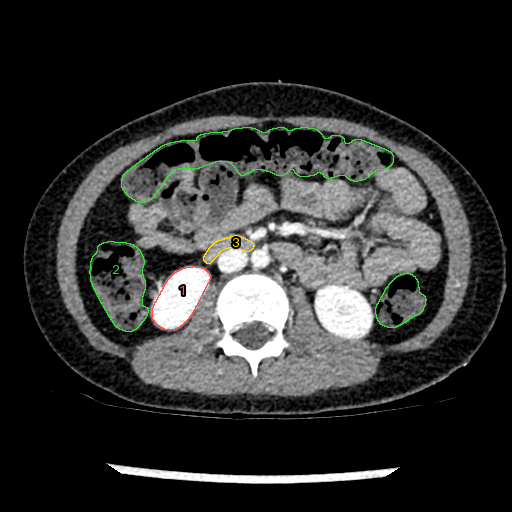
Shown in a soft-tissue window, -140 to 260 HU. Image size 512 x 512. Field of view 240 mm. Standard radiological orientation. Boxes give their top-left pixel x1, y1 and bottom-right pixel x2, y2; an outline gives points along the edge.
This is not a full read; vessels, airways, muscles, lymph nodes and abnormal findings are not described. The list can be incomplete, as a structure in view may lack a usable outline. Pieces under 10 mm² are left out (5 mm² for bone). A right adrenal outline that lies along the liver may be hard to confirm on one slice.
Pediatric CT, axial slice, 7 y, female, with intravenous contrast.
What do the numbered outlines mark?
1: right kidney
2: large intestine
3: duodenum
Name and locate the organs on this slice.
The large intestine is at outline [107, 241, 133, 244, 140, 250, 144, 259, 142, 273, 145, 289, 142, 304, 148, 308, 148, 312, 141, 324, 132, 331, 122, 330, 114, 325, 90, 281, 91, 258, 97, 246]; outline [242, 127, 262, 132, 277, 127, 288, 130, 314, 128, 325, 138, 340, 135, 346, 143, 361, 139, 384, 148, 392, 153, 393, 162, 365, 179, 353, 181, 344, 175, 326, 178, 319, 172, 299, 176, 292, 169, 283, 175, 261, 169, 240, 175, 230, 163, 216, 161, 199, 168, 176, 169, 154, 196, 144, 202, 135, 201, 122, 189, 122, 175, 160, 146, 180, 140, 195, 140, 204, 133]; x1=375 y1=272 x2=426 y2=327. Small intestine: outline [216, 163, 229, 164, 235, 171, 239, 182, 235, 201, 238, 205, 251, 182, 269, 186, 278, 198, 279, 181, 289, 174, 317, 183, 338, 178, 353, 186, 366, 187, 376, 172, 404, 167, 425, 190, 427, 204, 416, 217, 441, 235, 441, 257, 433, 269, 405, 270, 391, 275, 381, 285, 361, 291, 338, 283, 306, 289, 296, 271, 272, 254, 269, 247, 272, 241, 287, 241, 299, 245, 305, 254, 322, 253, 330, 261, 340, 257, 344, 240, 357, 239, 361, 264, 378, 246, 406, 248, 409, 245, 407, 241, 378, 236, 366, 228, 380, 197, 377, 189, 359, 212, 342, 221, 279, 208, 215, 239, 194, 253, 167, 252, 159, 245, 140, 247, 136, 242, 142, 236, 134, 232, 126, 219, 128, 205, 153, 200, 168, 178, 179, 170, 196, 171]. Right kidney: x1=151 y1=266 x2=210 y2=330. Duodenum at outline [234, 235, 241, 236, 251, 241, 254, 245, 253, 248, 249, 251, 245, 251, 229, 247, 222, 250, 210, 263, 206, 263, 203, 260, 204, 254, 214, 242]. Spinal canal: x1=241 y1=326 x2=265 y2=347. The left kidney is at x1=314 y1=287 x2=372 y2=339. The bones are at outline [247, 274, 258, 274, 275, 282, 284, 292, 288, 305, 287, 317, 281, 330, 286, 345, 278, 355, 261, 359, 255, 373, 244, 357, 228, 355, 219, 344, 225, 329, 217, 313, 218, 299, 231, 281] with a hole [251, 321, 261, 321, 276, 331, 276, 335, 257, 350, 244, 347, 230, 334, 243, 323]. Skin surface: outline [248, 82, 311, 85, 368, 102, 431, 137, 476, 181, 493, 210, 507, 247, 509, 284, 489, 333, 474, 355, 458, 370, 419, 393, 372, 407, 313, 415, 216, 415, 147, 407, 116, 397, 75, 372, 50, 346, 33, 315, 24, 277, 24, 244, 28, 225, 48, 186, 76, 156, 120, 126, 194, 94].